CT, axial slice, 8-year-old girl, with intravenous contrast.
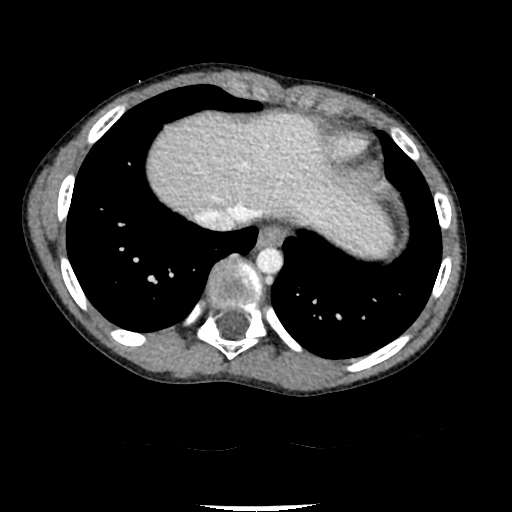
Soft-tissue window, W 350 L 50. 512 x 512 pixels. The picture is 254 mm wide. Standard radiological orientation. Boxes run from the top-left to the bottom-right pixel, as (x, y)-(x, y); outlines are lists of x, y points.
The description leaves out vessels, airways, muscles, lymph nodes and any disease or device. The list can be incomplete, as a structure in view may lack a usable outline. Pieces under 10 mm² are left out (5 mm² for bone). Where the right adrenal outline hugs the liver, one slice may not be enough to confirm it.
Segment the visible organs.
| Structure | Location |
|---|---|
| Right lung | outline (202, 84) (260, 106) (256, 109) (202, 107) (163, 122) (145, 150) (143, 179) (155, 201) (186, 222) (212, 232) (254, 228) (257, 231) (255, 242) (247, 252) (230, 251) (211, 265) (198, 299) (184, 317) (152, 331) (133, 331) (111, 321) (88, 298) (70, 262) (66, 228) (76, 177) (94, 145) (129, 110) (165, 92) with a hole (149, 273) (158, 278) (155, 286) (145, 279) |
| Liver | outline (273, 112) (311, 118) (315, 123) (319, 149) (332, 166) (383, 204) (397, 237) (388, 257) (358, 259) (313, 229) (276, 219) (260, 219) (231, 230) (210, 229) (175, 211) (152, 188) (147, 173) (148, 155) (156, 138) (168, 125) (202, 113) (246, 120) |
| Spinal canal | (216, 308)-(250, 337) |
| Esophagus | (255, 224)-(286, 249) |
| Left lung | outline (380, 133) (385, 133) (415, 165) (427, 185) (441, 237) (439, 266) (421, 310) (396, 337) (360, 355) (324, 357) (305, 347) (284, 326) (272, 304) (272, 287) (284, 267) (284, 242) (288, 238) (300, 241) (300, 232) (315, 236) (350, 260) (366, 264) (369, 272) (381, 270) (405, 254) (412, 239) (412, 219) (403, 191) (387, 176) |
| Heart | outline (336, 120) (363, 127) (376, 138) (383, 164) (383, 175) (378, 181) (370, 184) (357, 181) (343, 171) (324, 151) (320, 143) (320, 130) (327, 122) |
| Bones | (57, 176)-(73, 219); outline (63, 259) (65, 259) (68, 262) (81, 288) (85, 298) (84, 309) (72, 297) (64, 282) (61, 272) (61, 262); outline (118, 106) (120, 108) (122, 107) (123, 109) (119, 117) (96, 140) (90, 142) (88, 136) (94, 124) (101, 117); (111, 330)-(145, 346); (188, 306)-(199, 322); outline (250, 303) (254, 303) (254, 308) (259, 311) (261, 323) (265, 331) (264, 335) (255, 338) (257, 341) (254, 344) (240, 351) (231, 359) (229, 359) (220, 349) (199, 337) (198, 332) (201, 327) (209, 318) (212, 318) (218, 331) (218, 335) (222, 339) (229, 341) (239, 341) (244, 339) (251, 323) (252, 315) (243, 307); (242, 265)-(260, 292); outline (270, 309) (273, 311) (273, 313) (284, 330) (299, 346) (299, 350) (295, 350) (290, 347) (269, 322) (266, 315); outline (405, 336) (408, 338) (406, 342) (388, 358) (368, 368) (364, 368) (357, 371) (352, 371) (348, 369) (348, 367) (353, 364) (366, 358) (395, 340); (392, 130)-(418, 159); (433, 258)-(451, 296); (435, 194)-(451, 227) |
| Skin surface | outline (203, 63) (239, 64) (365, 92) (396, 110) (434, 155) (459, 204) (466, 243) (465, 272) (447, 322) (431, 345) (413, 362) (371, 383) (319, 395) (286, 395) (226, 382) (164, 383) (137, 375) (108, 358) (89, 343) (57, 307) (36, 272) (23, 233) (22, 203) (33, 172) (53, 145) (106, 99) (154, 76) |